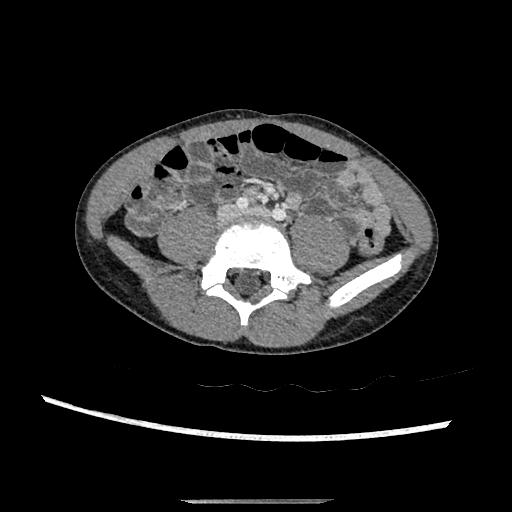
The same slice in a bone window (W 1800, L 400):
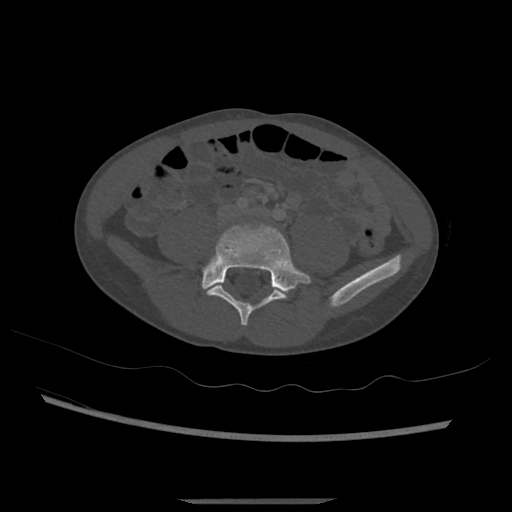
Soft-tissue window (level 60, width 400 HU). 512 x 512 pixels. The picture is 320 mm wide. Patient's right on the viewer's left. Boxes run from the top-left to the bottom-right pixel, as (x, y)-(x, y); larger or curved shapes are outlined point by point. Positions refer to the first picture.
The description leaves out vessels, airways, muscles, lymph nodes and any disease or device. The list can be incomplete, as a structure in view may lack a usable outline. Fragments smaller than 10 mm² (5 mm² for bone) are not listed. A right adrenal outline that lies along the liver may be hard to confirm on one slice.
Pediatric CT, axial slice, 10 y, male, with intravenous contrast.
Anatomy:
| Label | Position |
|---|---|
| Large intestine | outline (175, 144) (184, 150) (189, 160) (182, 175) (177, 197) (158, 231) (149, 238) (138, 237) (130, 232) (124, 224) (126, 212) (123, 203) (143, 176); (357, 225)-(383, 257); about 16.2 cm² on this slice |
| Small intestine | outline (263, 122) (278, 124) (363, 166) (389, 207) (389, 235) (384, 239) (375, 226) (365, 224) (351, 245) (330, 218) (287, 208) (271, 179) (253, 175) (242, 180) (261, 187) (254, 201) (239, 195) (230, 201) (192, 204) (179, 210) (174, 208) (191, 161) (184, 143) (232, 134); about 54.0 cm² on this slice |
| Skeleton | outline (261, 224) (275, 228) (283, 236) (294, 267) (308, 275) (310, 281) (299, 282) (287, 291) (285, 298) (274, 299) (257, 307) (248, 316) (247, 324) (242, 325) (238, 311) (230, 303) (219, 296) (206, 293) (201, 286) (202, 269) (215, 255) (217, 242) (225, 231) (236, 225) (249, 225) (253, 229) with a hole (230, 267) (252, 267) (269, 271) (273, 291) (254, 306) (234, 299) (220, 285); outline (398, 254) (401, 256) (401, 260) (400, 268) (396, 273) (368, 286) (348, 301) (338, 306) (334, 307) (330, 305) (330, 297) (343, 285) (376, 266) (386, 262) |
| Outer skin contour | outline (235, 108) (266, 116) (305, 114) (336, 124) (389, 160) (426, 200) (437, 227) (433, 268) (413, 299) (376, 331) (336, 347) (287, 355) (241, 353) (190, 343) (129, 311) (108, 295) (86, 270) (76, 246) (74, 227) (80, 198) (96, 172) (119, 151) (153, 132) (202, 114) |